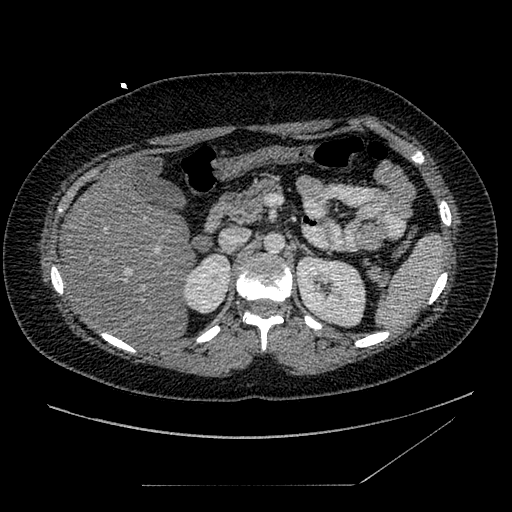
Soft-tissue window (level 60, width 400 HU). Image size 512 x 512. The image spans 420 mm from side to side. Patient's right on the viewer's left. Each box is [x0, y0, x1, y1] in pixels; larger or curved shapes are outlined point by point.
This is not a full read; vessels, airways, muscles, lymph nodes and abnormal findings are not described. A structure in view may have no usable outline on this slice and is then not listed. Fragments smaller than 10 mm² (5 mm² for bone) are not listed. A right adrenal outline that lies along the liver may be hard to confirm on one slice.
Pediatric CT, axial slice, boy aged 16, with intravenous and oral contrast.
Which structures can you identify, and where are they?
The spinal canal is at [252, 298, 273, 317]. The liver is at outline 131,161 132,184 146,202 176,213 184,219 191,233 207,236 213,242 210,249 193,263 183,280 181,291 187,311 183,334 169,345 151,349 143,349 100,329 77,308 66,289 58,255 62,224 77,199 103,172. The gallbladder is at [132, 156, 185, 207]. Spleen at outline 429,234 439,235 441,255 437,274 422,307 405,326 395,330 380,328 376,323 376,315 386,289 412,252 416,242. Pancreas: outline 265,172 279,175 281,182 277,189 272,190 267,194 265,203 257,218 250,223 241,223 231,219 230,211 236,200 258,175; outline 366,260 370,261 385,273 387,276 387,282 385,284 382,285 370,279 363,265. Duodenum at outline 228,192 233,194 233,199 218,227 214,231 207,231 205,228 206,221 212,207 223,195. The small intestine is at outline 386,161 394,163 416,188 413,216 401,235 374,252 325,252 310,246 300,230 301,199 294,184 296,178 309,174 330,184 376,187 374,170. Large intestine at outline 352,132 364,133 385,142 390,147 389,156 376,159 363,155 350,168 340,171 325,171 312,163 267,166 224,181 211,193 201,197 189,191 179,165 183,156 205,141 213,142 222,156 232,156 266,146 302,145; outline 412,224 416,224 418,226 418,232 410,249 403,257 399,259 393,259 392,254 407,229. The right kidney is at [185, 253, 230, 313]. Left kidney: outline 302,257 339,260 356,269 363,283 365,305 363,315 355,326 330,323 316,316 308,308 300,295 297,281 297,265. The bones are at [52, 268, 63, 291]; outline 104,334 108,334 121,340 130,346 132,350 130,351 123,349 110,343 103,337; outline 215,326 218,328 218,331 212,338 206,341 199,340 202,334; outline 287,269 291,274 291,289 289,294 280,301 276,301 267,297 250,299 241,295 238,292 236,283 242,275 249,279 256,280 265,286 273,286 276,284 276,282; outline 246,313 253,314 264,319 267,319 271,316 280,316 282,318 282,321 280,323 275,323 270,326 267,332 265,346 262,345 262,337 259,328 254,324 246,322 244,318 244,315; [305, 316, 320, 329]; outline 379,332 386,332 387,336 383,340 371,345 364,347 357,345 356,343 358,340; [413, 153, 423, 162]; outline 443,274 446,275 445,284 436,298 430,300 432,290 439,277; [440, 203, 450, 224]. Skin surface at outline 276,70 343,74 384,86 434,120 469,158 493,209 497,263 487,303 467,336 436,363 396,381 345,395 285,402 246,399 231,403 189,403 143,397 81,377 44,356 20,328 1,274 2,236 18,191 34,165 75,122 127,90 176,76.